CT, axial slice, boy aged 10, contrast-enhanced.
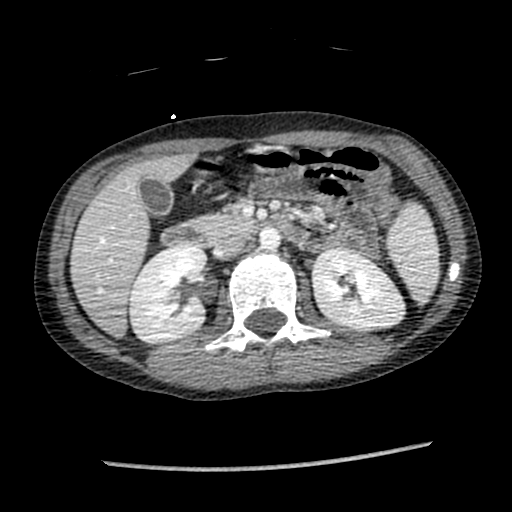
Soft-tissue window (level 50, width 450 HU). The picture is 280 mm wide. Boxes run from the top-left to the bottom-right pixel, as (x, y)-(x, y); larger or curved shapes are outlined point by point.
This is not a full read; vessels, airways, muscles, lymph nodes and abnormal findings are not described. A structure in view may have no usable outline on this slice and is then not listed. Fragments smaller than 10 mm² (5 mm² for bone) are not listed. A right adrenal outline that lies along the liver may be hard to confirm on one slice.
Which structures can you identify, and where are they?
Spinal canal: (248, 309)-(284, 334). Liver at outline (183, 153) (196, 154) (196, 157) (173, 181) (168, 182) (146, 172) (135, 182) (135, 196) (147, 215) (149, 234) (142, 261) (127, 294) (125, 332) (121, 338) (114, 337) (91, 320) (74, 290) (70, 254) (76, 228) (92, 200) (121, 171) (139, 162); about 29.7 cm² on this slice. The gallbladder is at (137, 175)-(173, 216); about 3.4 cm² on this slice. Spleen at outline (409, 199) (419, 202) (429, 215) (439, 253) (438, 283) (431, 298) (424, 304) (417, 303) (410, 294) (394, 266) (385, 241) (397, 211); about 11.9 cm² on this slice. The pancreas is at (188, 212)-(254, 239); about 4.2 cm² on this slice. The duodenum is at (161, 224)-(208, 246); about 2.1 cm² on this slice. Small intestine: outline (317, 165) (335, 165) (367, 177) (377, 228) (379, 261) (349, 247) (312, 249) (288, 229) (287, 226) (331, 227) (333, 224) (328, 214) (317, 204) (282, 198) (253, 198) (247, 194) (249, 184) (255, 180); about 20.1 cm² on this slice. Large intestine: outline (247, 145) (297, 145) (316, 148) (352, 145) (367, 148) (380, 156) (389, 167) (392, 174) (392, 190) (398, 198) (399, 206) (383, 226) (377, 216) (371, 180) (362, 171) (348, 167) (315, 165) (275, 171) (239, 170) (230, 164) (227, 151); about 14.0 cm² on this slice. Right kidney at outline (179, 244) (192, 245) (206, 254) (199, 278) (194, 283) (182, 283) (178, 300) (184, 304) (195, 295) (204, 309) (204, 322) (194, 333) (182, 339) (160, 344) (144, 343) (134, 334) (130, 325) (132, 286) (142, 268) (154, 256); about 17.6 cm² on this slice. Left kidney at outline (336, 247) (345, 247) (360, 254) (389, 276) (405, 306) (401, 321) (387, 327) (352, 330) (335, 324) (319, 310) (312, 285) (314, 261) (321, 252); about 17.5 cm² on this slice. The skeleton is at outline (256, 251) (276, 255) (290, 267) (296, 286) (296, 319) (305, 326) (330, 332) (328, 335) (301, 339) (295, 343) (286, 336) (278, 339) (275, 336) (288, 318) (276, 307) (264, 304) (253, 310) (243, 321) (243, 325) (257, 337) (247, 343) (242, 351) (227, 346) (206, 349) (207, 345) (232, 328) (234, 313) (229, 297) (232, 273) (243, 260) (258, 255); (449, 263)-(459, 280). Outer skin contour: outline (292, 110) (338, 114) (400, 130) (427, 148) (453, 177) (471, 212) (481, 253) (477, 292) (455, 330) (427, 355) (368, 381) (336, 389) (282, 391) (213, 401) (183, 399) (137, 389) (99, 375) (69, 356) (53, 340) (40, 318) (34, 291) (34, 266) (44, 218) (58, 190) (70, 175) (106, 147) (161, 124) (211, 115).